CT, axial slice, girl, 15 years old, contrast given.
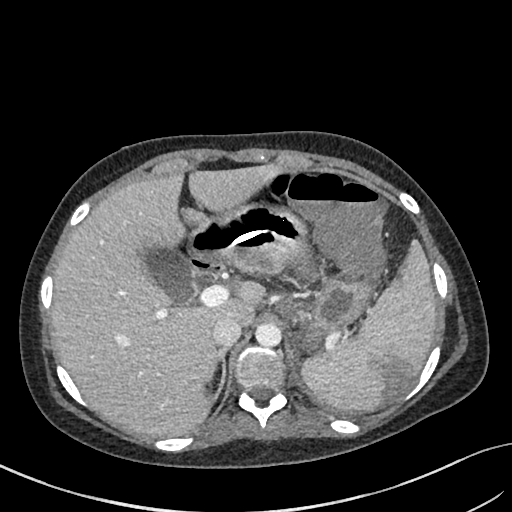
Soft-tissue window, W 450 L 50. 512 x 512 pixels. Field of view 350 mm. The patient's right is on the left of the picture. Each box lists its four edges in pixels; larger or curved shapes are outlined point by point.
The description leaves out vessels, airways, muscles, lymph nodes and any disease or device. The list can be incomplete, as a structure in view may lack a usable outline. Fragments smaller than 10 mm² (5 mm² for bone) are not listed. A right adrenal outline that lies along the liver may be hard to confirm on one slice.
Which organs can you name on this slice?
Liver, gallbladder, stomach, duodenum, right adrenal gland, spinal canal, large intestine, small intestine and spleen.
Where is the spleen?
Outline (414, 238) (419, 241) (427, 262) (435, 302) (433, 340) (415, 382) (403, 397) (374, 411) (349, 411) (324, 403) (304, 381) (302, 365) (311, 356) (321, 354) (359, 332) (378, 299) (398, 274).
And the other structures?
Liver: outline (265, 164) (275, 164) (283, 169) (250, 197) (189, 227) (175, 244) (150, 242) (136, 249) (141, 268) (149, 281) (175, 307) (218, 306) (231, 297) (234, 286) (240, 281) (253, 282) (265, 290) (249, 325) (243, 326) (230, 317) (222, 317) (213, 325) (217, 349) (205, 388) (210, 402) (205, 418) (190, 432) (165, 438) (138, 435) (113, 425) (84, 400) (52, 346) (54, 277) (70, 238) (98, 203) (122, 187) (182, 172) (177, 203) (181, 207) (195, 209) (189, 186) (192, 172) (235, 170)
Gallbladder: left=138, top=244, right=198, bottom=305
Stomach: outline (251, 201) (275, 202) (298, 214) (309, 228) (313, 247) (311, 257) (275, 275) (266, 276) (187, 253) (186, 239) (199, 225) (234, 206); outline (363, 278) (372, 280) (378, 287) (360, 317) (349, 327) (331, 332) (320, 353) (305, 351) (301, 345) (301, 339) (314, 317) (316, 294) (319, 289) (327, 281) (333, 279) (349, 281)
Duodenum: left=188, top=257, right=226, bottom=276
Right adrenal gland: outline (220, 348) (224, 349) (225, 351) (226, 371) (223, 385) (219, 395) (213, 402) (222, 371) (222, 363) (220, 361) (217, 364) (210, 381) (210, 377) (212, 368) (218, 358)
Spinal canal: left=248, top=385, right=273, bottom=403
Large intestine: outline (282, 172) (336, 173) (345, 180) (364, 184) (389, 203) (382, 227) (387, 263) (379, 283) (370, 277) (343, 279) (336, 275) (336, 261) (324, 257) (317, 250) (310, 223) (289, 206) (285, 198) (275, 197) (269, 192) (269, 183)
Small intestine: left=292, top=257, right=320, bottom=283
Bones: left=41, top=277, right=52, bottom=307; outline (58, 366) (63, 368) (67, 373) (85, 404) (80, 403) (76, 400) (64, 387) (58, 376); outline (84, 204) (88, 205) (88, 212) (81, 220) (73, 225) (70, 221) (74, 212); left=156, top=438, right=192, bottom=450; outline (252, 347) (268, 348) (273, 351) (275, 355) (249, 352) (241, 359) (239, 359) (240, 355) (247, 348); outline (243, 393) (245, 393) (251, 398) (254, 401) (254, 405) (258, 408) (266, 408) (270, 404) (270, 400) (279, 393) (285, 398) (286, 402) (282, 407) (273, 411) (268, 416) (266, 424) (262, 427) (259, 420) (254, 414) (244, 409) (239, 404) (239, 399); left=331, top=420, right=358, bottom=433; outline (403, 193) (410, 196) (417, 204) (418, 211) (416, 213) (408, 209) (402, 203) (400, 195); outline (436, 348) (439, 349) (439, 356) (431, 375) (415, 393) (407, 398) (408, 395) (418, 385) (421, 373) (426, 362) (430, 354); left=433, top=264, right=447, bottom=297
Skin surface: outline (292, 130) (338, 134) (375, 148) (404, 170) (435, 204) (467, 258) (485, 313) (489, 356) (479, 384) (451, 407) (390, 437) (333, 457) (289, 465) (247, 469) (148, 465) (98, 451) (58, 429) (39, 409) (28, 388) (20, 355) (19, 318) (22, 290) (32, 256) (67, 191) (101, 159) (145, 140) (186, 134) (253, 134)